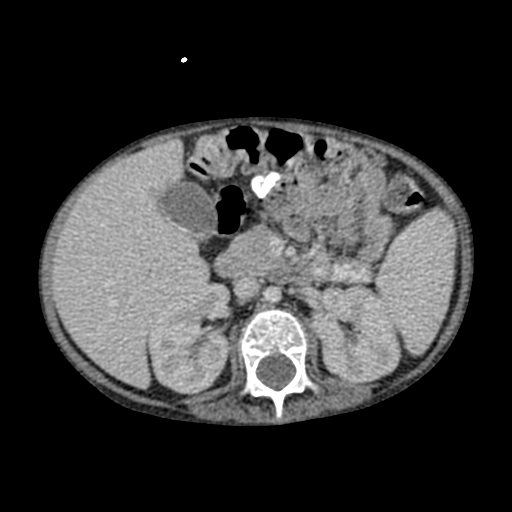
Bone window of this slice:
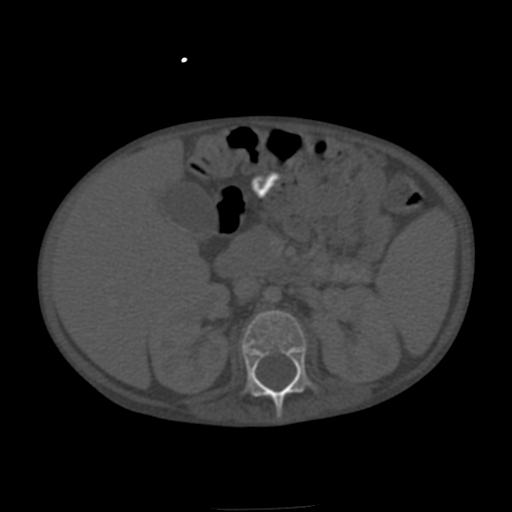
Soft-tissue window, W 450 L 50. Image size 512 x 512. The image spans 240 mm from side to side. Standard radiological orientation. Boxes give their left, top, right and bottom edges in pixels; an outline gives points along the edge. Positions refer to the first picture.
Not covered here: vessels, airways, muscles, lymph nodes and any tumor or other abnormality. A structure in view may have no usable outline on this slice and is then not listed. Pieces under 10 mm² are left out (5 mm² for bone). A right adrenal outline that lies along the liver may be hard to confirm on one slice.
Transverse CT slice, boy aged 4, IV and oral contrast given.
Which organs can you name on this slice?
Vertebral canal, liver, gallbladder, spleen, pancreas, duodenum, small bowel, large bowel, right kidney and left kidney.
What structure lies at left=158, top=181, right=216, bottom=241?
Gallbladder.
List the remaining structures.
Vertebral canal: left=256, top=356, right=295, bottom=389
Liver: outline (174, 139) (182, 143) (184, 176) (157, 199) (157, 206) (166, 222) (197, 244) (198, 254) (209, 263) (210, 279) (198, 288) (174, 294) (149, 327) (146, 348) (150, 384) (142, 390) (103, 369) (72, 339) (54, 301) (53, 263) (64, 226) (92, 182) (133, 154); area 50.6 cm²
Spleen: outline (434, 206) (443, 208) (454, 224) (454, 278) (437, 333) (427, 350) (415, 357) (406, 348) (375, 282) (397, 235); area 17.8 cm²
Pancreas: left=230, top=225, right=280, bottom=271; area 3.5 cm²
Duodenum: outline (225, 249) (228, 250) (230, 259) (233, 263) (240, 270) (246, 273) (244, 276) (230, 279) (220, 277) (215, 272) (213, 268) (214, 259) (220, 251); left=267, top=265, right=313, bottom=285; area 3.0 cm²
Small bowel: outline (363, 166) (378, 168) (386, 177) (378, 212) (390, 216) (393, 232) (370, 282) (318, 283) (314, 279) (314, 264) (302, 263) (301, 260) (311, 245) (306, 241) (293, 241) (281, 224) (261, 216) (262, 199) (253, 194) (249, 180) (256, 175) (273, 172) (297, 176) (313, 172) (318, 179) (340, 176) (351, 180); area 24.3 cm²
Large bowel: outline (235, 124) (280, 126) (333, 137) (359, 148) (367, 146) (377, 153) (384, 153) (387, 162) (384, 165) (362, 162) (353, 176) (342, 173) (319, 176) (313, 167) (302, 174) (288, 169) (245, 174) (238, 167) (230, 180) (240, 182) (246, 190) (247, 216) (235, 236) (219, 237) (216, 235) (218, 217) (214, 197) (220, 182) (193, 178) (186, 170) (185, 161) (194, 153) (195, 144) (201, 136); left=383, top=170, right=426, bottom=215; area 23.6 cm²
Right kidney: outline (212, 283) (225, 286) (228, 299) (214, 306) (202, 318) (198, 338) (185, 349) (196, 359) (202, 345) (219, 335) (226, 342) (225, 360) (215, 378) (205, 388) (193, 393) (177, 392) (155, 377) (148, 336) (173, 297); area 13.0 cm²
Left kidney: outline (354, 284) (375, 293) (385, 305) (400, 353) (398, 364) (391, 373) (364, 382) (351, 382) (327, 369) (322, 360) (322, 342) (313, 326) (315, 319) (327, 314) (322, 304) (324, 289) (334, 287) (346, 290); area 14.1 cm²
Bone: outline (270, 310) (288, 313) (301, 326) (306, 339) (304, 370) (311, 383) (311, 385) (305, 385) (302, 391) (293, 391) (283, 397) (279, 416) (270, 396) (255, 396) (248, 389) (245, 390) (248, 379) (241, 349) (241, 341) (248, 325) (259, 313) with a hole (275, 351) (288, 356) (296, 367) (293, 379) (279, 391) (265, 386) (255, 374) (258, 362)
Body surface (skin): outline (256, 119) (320, 122) (380, 138) (419, 158) (449, 184) (467, 212) (474, 252) (471, 289) (459, 328) (442, 357) (414, 383) (373, 405) (338, 415) (279, 425) (237, 426) (167, 419) (125, 407) (99, 391) (73, 367) (46, 325) (39, 298) (38, 265) (48, 226) (73, 187) (101, 161) (131, 142) (153, 132) (191, 122)